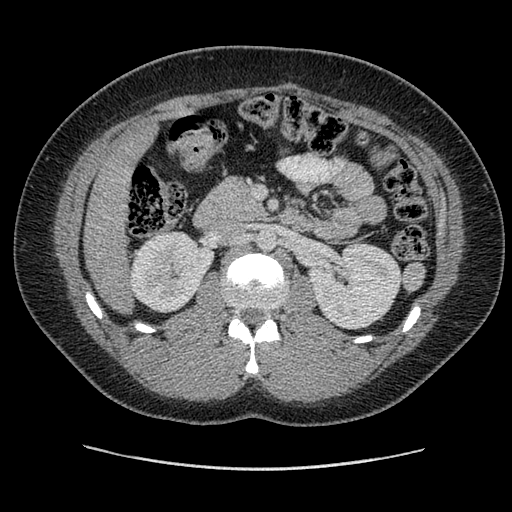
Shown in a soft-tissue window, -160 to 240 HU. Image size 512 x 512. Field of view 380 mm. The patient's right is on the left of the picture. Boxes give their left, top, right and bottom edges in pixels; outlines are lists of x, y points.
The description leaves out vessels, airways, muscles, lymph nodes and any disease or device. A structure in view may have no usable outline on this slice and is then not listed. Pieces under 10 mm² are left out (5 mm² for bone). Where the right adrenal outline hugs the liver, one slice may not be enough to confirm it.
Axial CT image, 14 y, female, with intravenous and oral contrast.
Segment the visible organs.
| Structure | Location |
|---|---|
| Vertebral canal | left=243, top=307, right=262, bottom=324 |
| Liver | outline (150, 123) (157, 124) (159, 129) (132, 174) (125, 211) (124, 243) (133, 303) (131, 312) (125, 314) (106, 304) (92, 285) (82, 239) (84, 215) (98, 171) (110, 150) (121, 139); area 38.9 cm² |
| Pancreas | left=230, top=198, right=266, bottom=220; area 3.3 cm² |
| Duodenum | outline (230, 177) (239, 178) (249, 184) (249, 190) (245, 196) (212, 222) (200, 227) (192, 225) (191, 220) (201, 199) (217, 184); left=281, top=210, right=315, bottom=230; area 11.4 cm² |
| Small bowel | outline (292, 153) (309, 153) (321, 158) (344, 160) (369, 170) (374, 176) (373, 190) (385, 203) (383, 219) (342, 239) (316, 235) (316, 220) (338, 210) (343, 202) (331, 186) (309, 193) (282, 172) (277, 166) (277, 159); left=366, top=145, right=389, bottom=167; area 30.1 cm² |
| Large bowel | outline (140, 163) (152, 167) (163, 179) (183, 187) (187, 195) (187, 203) (180, 218) (171, 226) (148, 235) (133, 234) (127, 227) (131, 180); outline (190, 112) (202, 112) (214, 117) (225, 125) (228, 132) (227, 137) (210, 160) (198, 169) (189, 169) (180, 164) (166, 140) (166, 134) (171, 123) (177, 117); outline (265, 93) (287, 94) (319, 106) (350, 122) (362, 137) (356, 142) (344, 139) (327, 156) (320, 156) (301, 140) (288, 139) (275, 126) (254, 125) (241, 116) (238, 108) (245, 100); outline (394, 152) (403, 162) (416, 168) (427, 207) (422, 226) (428, 252) (425, 257) (414, 261) (398, 259) (391, 251) (395, 235) (404, 227) (404, 224) (395, 217) (392, 211) (391, 195) (382, 184) (382, 176) (394, 166) (389, 159); area 72.6 cm² |
| Right kidney | outline (171, 231) (189, 236) (199, 248) (211, 249) (213, 258) (185, 303) (171, 311) (157, 312) (142, 303) (133, 292) (130, 283) (131, 269) (136, 254) (146, 241) (155, 235); area 26.6 cm² |
| Left kidney | outline (353, 244) (373, 246) (390, 254) (401, 277) (393, 302) (384, 315) (364, 327) (344, 328) (331, 322) (319, 308) (310, 271) (313, 267) (337, 263) (343, 250); area 31.0 cm² |
| Bone | outline (87, 293) (93, 297) (93, 299) (100, 309) (102, 314) (101, 317) (98, 317) (88, 305) (86, 300); left=136, top=323, right=154, bottom=332; left=227, top=253, right=284, bottom=287; outline (236, 318) (248, 329) (252, 338) (255, 336) (256, 331) (268, 319) (273, 321) (276, 325) (278, 339) (269, 342) (259, 342) (255, 340) (253, 343) (255, 362) (258, 367) (258, 370) (255, 373) (248, 372) (245, 368) (250, 359) (250, 345) (248, 343) (244, 343) (239, 338) (232, 337) (228, 332) (229, 325); left=354, top=336, right=371, bottom=342; outline (416, 306) (419, 308) (419, 315) (410, 328) (404, 331) (404, 324) (411, 311) |
| Body surface (skin) | outline (210, 46) (308, 48) (344, 54) (384, 68) (437, 103) (465, 134) (487, 171) (501, 210) (505, 238) (503, 272) (493, 307) (460, 349) (414, 391) (383, 411) (346, 423) (315, 427) (296, 427) (255, 418) (194, 425) (143, 415) (116, 403) (94, 387) (40, 329) (22, 299) (14, 269) (14, 227) (26, 179) (47, 140) (71, 112) (119, 76) (170, 54) |